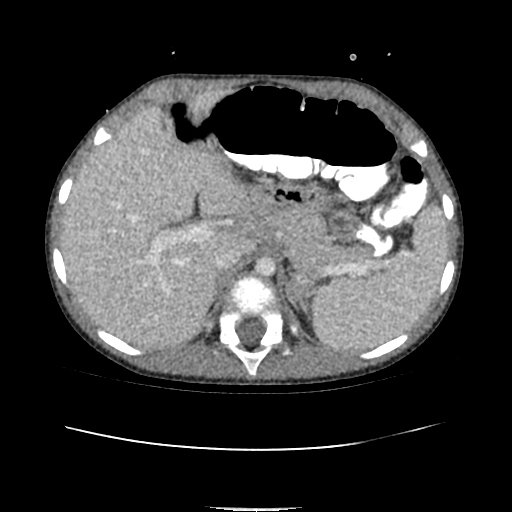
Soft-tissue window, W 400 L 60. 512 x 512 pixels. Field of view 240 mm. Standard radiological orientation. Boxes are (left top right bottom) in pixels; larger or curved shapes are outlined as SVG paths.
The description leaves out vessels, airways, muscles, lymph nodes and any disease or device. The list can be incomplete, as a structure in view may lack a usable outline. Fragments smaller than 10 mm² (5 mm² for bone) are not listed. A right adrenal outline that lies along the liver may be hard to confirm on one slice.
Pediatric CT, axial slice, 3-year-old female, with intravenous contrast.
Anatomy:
Spinal canal: outline M248 317L258 319L264 327L263 337L259 342L254 344L244 343L239 339L237 335L238 325L242 320Z
Liver: outline M151 107L167 114L178 143L207 148L228 159L242 205L254 213L258 223L253 250L242 253L226 247L215 253V282L199 329L181 342L162 347L131 343L98 324L84 309L72 288L62 251L64 214L79 173L105 143Z; outline M218 90L230 91L213 102L202 115H194L189 104L190 98L196 94Z; 70.3 cm²
Spleen: outline M433 202L440 206L445 217L447 250L435 291L417 319L396 336L369 347H338L317 337L312 328V303L318 288L335 278L365 276L405 259L413 250L414 221L421 210Z; 21.9 cm²
Stomach: outline M264 184L305 185L324 188L331 194L332 204L325 211L269 210L264 207L260 196V187Z; (291 270 319 296); 4.9 cm²
Pancreas: outline M277 212L318 213L325 221V241L328 244L367 246L371 248V254L364 259L332 263L319 271L297 269L293 266L282 243L283 233L279 229L264 228L260 224L263 216Z; 7.6 cm²
Duodenum: (241 184 261 209)
Small intestine: outline M337 210H345L355 217V221L351 228L354 236L353 240L340 241L334 235L330 227L329 220L331 215Z; 1.5 cm²
Large intestine: outline M250 85H282L305 94L346 98L362 104L376 112L392 130L400 147L419 161L427 179V199L409 220L388 232L393 238L388 252L375 257L374 249L360 240L353 229L358 222H366L372 209L398 189L396 182L372 197L355 201L331 179L317 176L289 178L255 171L235 162L218 148L183 143L176 138L170 103L183 100L191 114L201 118L222 97Z; 43.9 cm²
Left adrenal gland: (285 279 307 313)
Bones: (53 249 66 282); (59 179 72 203); (94 128 110 144); (98 331 139 354); outline M267 311L270 313L279 314L280 316L281 340L277 343H273L270 346L269 350L258 363L255 373L251 374L243 361L226 343L221 341L220 319L225 314L237 313L239 317L234 322V331L239 341L235 346L242 351L254 353L262 351L266 347L261 343V340L267 329V322L262 314Z; outline M245 278H254L258 280L271 292V299L266 304L265 303L263 305L262 309L257 312L251 310L242 311L241 308L238 306V303L234 300L233 290L238 286L237 283Z; (362 335 406 358); (411 140 426 156); (440 261 454 292); (442 194 453 218)
Skin surface: outline M177 73L252 78H348L383 93L422 128L441 158L459 199L463 254L457 287L447 311L413 351L377 372L328 383L279 387L202 385L134 373L101 354L74 329L56 299L46 263V215L56 179L74 148L101 116L146 82Z